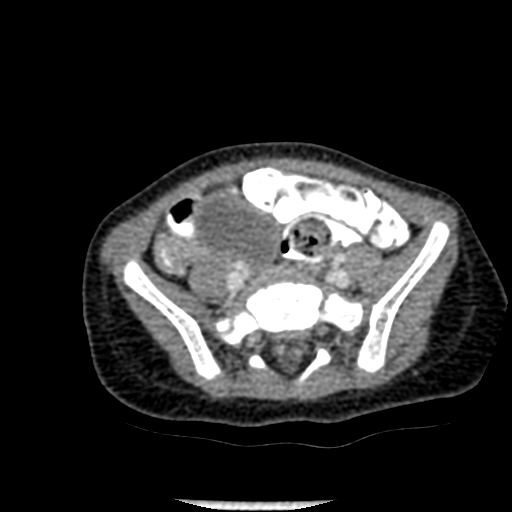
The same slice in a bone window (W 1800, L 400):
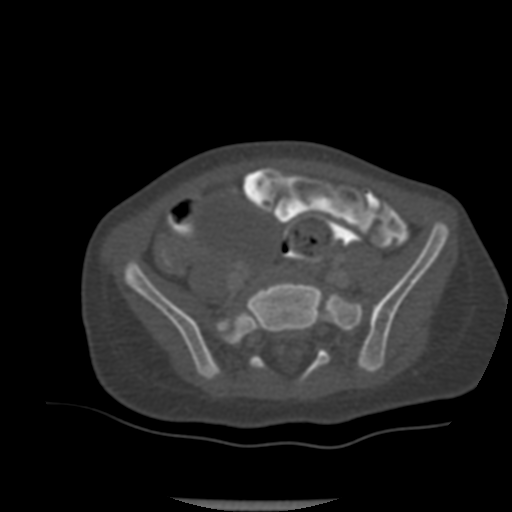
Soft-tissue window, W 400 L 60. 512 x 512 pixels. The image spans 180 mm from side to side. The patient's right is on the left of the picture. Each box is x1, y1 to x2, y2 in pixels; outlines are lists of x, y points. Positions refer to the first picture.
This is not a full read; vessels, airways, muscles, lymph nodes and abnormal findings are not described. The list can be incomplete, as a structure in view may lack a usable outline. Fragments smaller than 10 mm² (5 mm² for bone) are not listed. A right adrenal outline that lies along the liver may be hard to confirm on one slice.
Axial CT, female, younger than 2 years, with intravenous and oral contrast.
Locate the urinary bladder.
Outline [219, 194, 243, 198, 277, 222, 278, 250, 271, 260, 258, 266, 232, 261, 218, 255, 200, 240, 194, 227, 196, 206, 203, 198].
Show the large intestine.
At x1=154 y1=198 x2=195 y2=274; outline [260, 166, 275, 166, 370, 188, 403, 216, 409, 227, 409, 236, 390, 250, 356, 244, 312, 259, 287, 256, 283, 250, 281, 224, 251, 200, 242, 187, 244, 175].
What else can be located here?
Bones: outline [131, 261, 134, 261, 139, 266, 151, 283, 165, 297, 196, 322, 205, 345, 219, 369, 219, 373, 210, 378, 199, 374, 190, 351, 178, 329, 157, 307, 126, 283, 124, 270]; x1=218 y1=322 x2=226 y2=329; outline [282, 282, 311, 284, 317, 287, 322, 294, 317, 309, 323, 315, 327, 313, 324, 309, 326, 300, 334, 293, 346, 302, 359, 303, 362, 317, 350, 330, 342, 329, 320, 316, 310, 327, 304, 329, 268, 331, 258, 326, 246, 333, 237, 343, 226, 341, 223, 337, 234, 330, 236, 316, 242, 312, 251, 314, 246, 307, 247, 300, 258, 290]; x1=251 y1=357 x2=261 y2=365; x1=302 y1=349 x2=329 y2=378; outline [436, 222, 445, 224, 448, 229, 445, 243, 435, 260, 398, 306, 387, 337, 383, 364, 373, 372, 367, 371, 358, 365, 358, 357, 370, 330, 369, 320, 372, 308, 415, 261]
Skin surface: outline [263, 141, 298, 141, 334, 148, 436, 188, 461, 207, 508, 296, 507, 309, 486, 364, 468, 388, 446, 398, 346, 421, 260, 427, 157, 419, 127, 407, 106, 389, 90, 355, 81, 301, 84, 261, 96, 229, 119, 204, 179, 164, 213, 149]